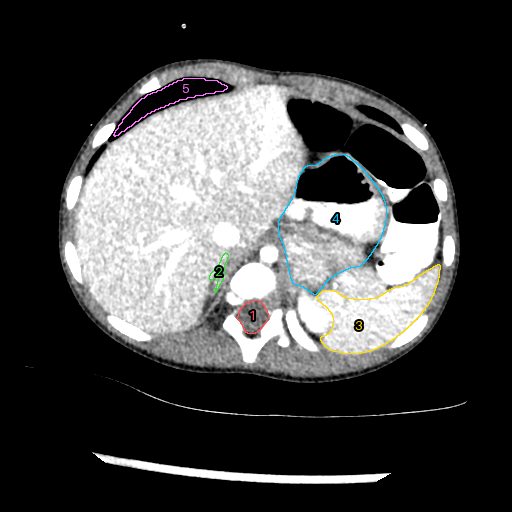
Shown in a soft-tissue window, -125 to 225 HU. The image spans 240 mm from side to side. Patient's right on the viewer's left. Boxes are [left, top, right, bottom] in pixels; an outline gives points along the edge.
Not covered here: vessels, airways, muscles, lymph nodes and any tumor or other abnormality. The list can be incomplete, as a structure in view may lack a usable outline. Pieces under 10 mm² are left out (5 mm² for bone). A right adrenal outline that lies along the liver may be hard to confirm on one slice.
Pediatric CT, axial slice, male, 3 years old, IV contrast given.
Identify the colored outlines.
1: spinal canal
2: right adrenal gland
3: spleen
4: stomach
5: right lung
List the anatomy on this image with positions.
Spinal canal: [237, 300, 268, 333]
Right lung: outline 183,78 217,80 226,85 227,88 223,91 196,95 170,103 148,113 118,135 113,135 122,119 141,98; about 4.3 cm² on this slice
Left lung: [365, 109, 394, 125]
Liver: outline 263,85 283,86 283,110 304,154 292,193 265,239 256,249 247,249 232,223 220,221 214,227 213,241 224,249 217,263 195,289 195,300 201,310 196,321 186,329 148,333 108,312 86,284 75,240 78,202 102,153 113,141 159,112 193,100; about 80.9 cm² on this slice
Spleen: outline 437,264 440,265 439,277 428,305 395,338 360,353 333,351 321,342 320,337 327,334 333,324 332,314 316,297 321,291 333,290 354,299 374,298 391,288 407,284; about 12.4 cm² on this slice
Stomach: outline 334,154 349,156 375,183 385,201 386,220 381,238 364,263 334,275 313,294 294,284 290,278 284,247 278,235 278,220 292,198 302,169; about 23.1 cm² on this slice
Pancreas: [336, 266, 385, 297]; about 2.7 cm² on this slice
Large intestine: outline 287,87 367,118 418,149 431,175 441,209 439,252 433,264 404,283 389,287 384,283 369,260 386,229 388,201 371,175 345,152 336,151 318,161 308,162 302,142 285,110; about 27.4 cm² on this slice
Right adrenal gland: [209, 252, 228, 293]
Right kidney: [197, 280, 211, 305]
Left kidney: [297, 289, 331, 334]; about 2.3 cm² on this slice
Skeleton: [65, 242, 82, 282]; [66, 176, 82, 208]; [92, 123, 114, 147]; outline 111,315 116,316 135,326 148,334 150,338 148,340 136,340 127,336 117,330 108,321 108,316; [140, 77, 159, 93]; outline 277,309 281,310 282,312 281,326 283,333 288,340 288,344 286,346 278,344 278,340 280,338 279,334 272,336 260,348 255,359 252,362 244,361 241,348 236,339 224,328 224,321 228,316 233,315 241,324 241,333 246,338 251,340 257,339 261,336 260,331 270,318 271,313; [232, 262, 275, 299]; outline 289,310 293,310 295,312 296,319 300,327 317,348 315,351 309,350 301,346 292,336 286,320 286,314; outline 421,315 427,316 426,324 422,330 408,342 400,346 392,347 391,345 394,340; [402, 124, 428, 150]; [433, 179, 447, 200]; [443, 236, 454, 265]
Outer skin contour: outline 197,60 221,60 348,80 392,102 426,129 451,183 459,232 459,257 453,286 439,318 427,335 408,352 369,373 328,382 306,383 243,373 195,372 164,365 127,348 100,329 83,310 68,284 59,252 60,200 68,173 97,124 135,85 160,68